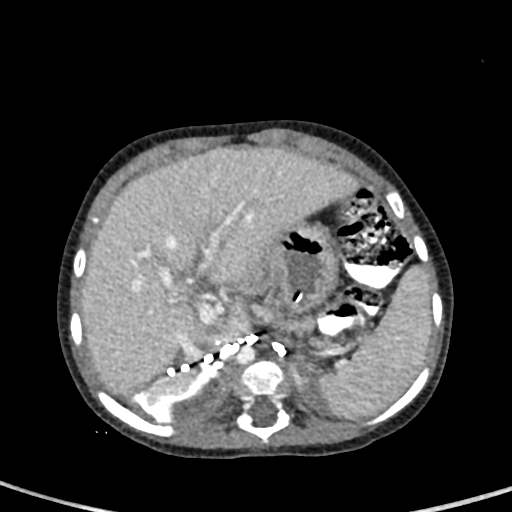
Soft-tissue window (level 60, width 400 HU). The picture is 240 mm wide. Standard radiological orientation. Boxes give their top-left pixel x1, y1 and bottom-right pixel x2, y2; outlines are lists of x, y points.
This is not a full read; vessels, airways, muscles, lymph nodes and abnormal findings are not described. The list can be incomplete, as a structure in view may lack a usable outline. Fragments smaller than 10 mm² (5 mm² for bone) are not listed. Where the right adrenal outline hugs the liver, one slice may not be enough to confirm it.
Pediatric CT, axial slice, boy aged 3, with contrast.
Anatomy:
| Label | Position |
|---|---|
| Spinal canal | x1=250 y1=400 x2=275 y2=425 |
| Liver | outline [217, 148, 268, 148, 301, 154, 350, 174, 357, 184, 342, 197, 285, 227, 256, 262, 247, 283, 247, 334, 229, 337, 213, 351, 187, 339, 154, 378, 132, 391, 116, 394, 105, 386, 96, 371, 84, 326, 83, 285, 95, 242, 114, 202, 130, 183, 160, 168] |
| Spleen | outline [412, 266, 419, 266, 425, 271, 430, 295, 430, 333, 419, 372, 407, 389, 376, 415, 354, 420, 334, 414, 318, 387, 320, 379, 342, 368, 377, 328, 404, 274] |
| Stomach | outline [301, 220, 313, 220, 327, 228, 336, 255, 338, 279, 332, 293, 321, 304, 303, 313, 291, 314, 275, 309, 261, 297, 250, 294, 248, 287, 256, 265, 276, 238] |
| Pancreas | outline [251, 302, 256, 302, 264, 307, 289, 316, 300, 317, 309, 315, 315, 320, 315, 327, 311, 334, 307, 337, 298, 337, 291, 335, 285, 331, 269, 326, 259, 321, 253, 315, 250, 309] |
| Large intestine | outline [369, 184, 377, 189, 408, 233, 414, 255, 385, 287, 383, 305, 366, 327, 328, 337, 318, 330, 317, 313, 347, 282, 334, 237, 337, 205, 359, 187] |
| Right adrenal gland | x1=188 y1=363 x2=215 y2=394 |
| Left adrenal gland | x1=290 y1=362 x2=302 y2=392 |
| Right kidney | outline [194, 369, 197, 371, 197, 374, 191, 385, 182, 394, 163, 395, 153, 405, 149, 405, 146, 402, 146, 392, 158, 381, 165, 378, 183, 374] |
| Bones | x1=71 y1=314 x2=81 y2=344; x1=74 y1=250 x2=85 y2=276; outline [100, 393, 104, 393, 122, 407, 150, 424, 159, 426, 170, 426, 172, 432, 166, 436, 150, 433, 135, 428, 114, 415, 101, 401, 99, 397]; outline [274, 399, 276, 399, 281, 404, 281, 408, 289, 417, 287, 425, 270, 434, 266, 438, 266, 441, 254, 433, 249, 432, 240, 427, 237, 420, 244, 411, 242, 406, 245, 400, 252, 400, 253, 402, 253, 404, 247, 411, 251, 419, 251, 426, 255, 428, 266, 428, 274, 425, 278, 419, 279, 411, 279, 409, 273, 401]; x1=242 y1=361 x2=282 y2=393; outline [425, 369, 427, 369, 427, 377, 425, 382, 420, 390, 405, 405, 386, 418, 376, 422, 371, 422, 388, 410, 402, 397]; x1=387 y1=193 x2=403 y2=217; x1=414 y1=236 x2=427 y2=260; x1=432 y1=294 x2=441 y2=324 |
| Skin surface | outline [259, 120, 301, 120, 336, 128, 371, 147, 398, 174, 430, 222, 449, 267, 453, 314, 447, 356, 439, 381, 421, 410, 399, 429, 362, 448, 320, 457, 211, 460, 166, 455, 133, 441, 108, 425, 90, 408, 74, 383, 62, 352, 56, 312, 64, 247, 92, 181, 106, 162, 126, 145, 171, 128] |